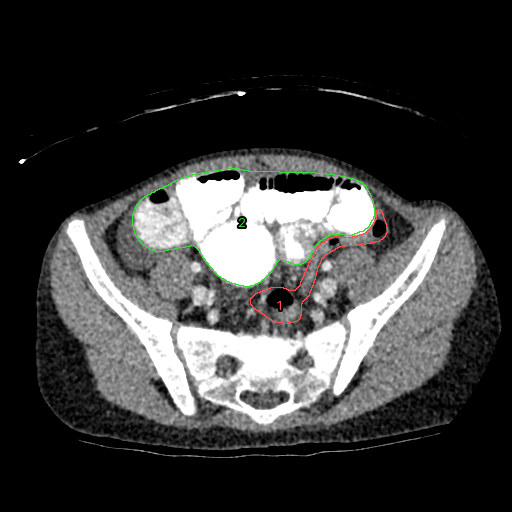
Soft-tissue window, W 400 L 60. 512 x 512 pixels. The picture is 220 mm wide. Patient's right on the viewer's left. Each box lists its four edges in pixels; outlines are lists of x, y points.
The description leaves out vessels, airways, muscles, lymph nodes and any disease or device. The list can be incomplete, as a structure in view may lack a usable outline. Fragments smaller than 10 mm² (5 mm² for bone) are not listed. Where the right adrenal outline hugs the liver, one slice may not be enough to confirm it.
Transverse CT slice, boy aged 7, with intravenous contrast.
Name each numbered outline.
1: large intestine
2: small intestine
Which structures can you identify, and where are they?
Small intestine: outline (227, 168) (315, 172) (353, 178) (362, 182) (371, 195) (373, 219) (363, 231) (327, 236) (301, 264) (280, 259) (264, 279) (250, 286) (231, 283) (218, 276) (193, 245) (155, 251) (138, 240) (132, 214) (144, 196) (185, 176). Large intestine at outline (377, 209) (381, 210) (386, 223) (387, 232) (385, 236) (375, 242) (340, 246) (326, 254) (317, 268) (309, 295) (301, 304) (301, 315) (297, 321) (275, 322) (252, 307) (250, 298) (257, 292) (270, 287) (294, 290) (300, 284) (315, 249) (322, 242) (333, 236) (351, 237) (364, 233) (376, 218). Bones: outline (74, 220) (83, 222) (90, 245) (105, 273) (120, 293) (145, 312) (171, 322) (170, 336) (174, 352) (183, 365) (189, 392) (193, 398) (194, 411) (191, 414) (185, 414) (174, 401) (136, 333) (92, 285) (67, 233) (68, 225); outline (336, 322) (346, 332) (328, 385) (307, 404) (265, 424) (247, 413) (201, 395) (198, 390) (201, 381) (191, 374) (177, 342) (181, 326) (228, 332) (234, 336) (240, 334) (255, 338) (265, 335) (303, 342) (308, 335) with a hole (302, 345) (315, 361) (315, 366) (308, 371) (296, 370) (286, 361) with a hole (223, 353) (234, 355) (243, 362) (228, 381) (212, 377) (213, 363) with a hole (260, 386) (284, 389) (290, 393) (290, 398) (270, 410) (254, 409) (239, 399) (243, 389) (253, 390); outline (441, 220) (444, 221) (443, 233) (423, 279) (380, 328) (343, 390) (338, 394) (334, 393) (335, 378) (350, 336) (348, 313) (387, 289) (407, 267) (432, 227). The skin surface is at outline (255, 147) (292, 148) (328, 156) (373, 176) (404, 196) (442, 203) (461, 217) (485, 258) (499, 305) (495, 343) (467, 398) (448, 420) (438, 426) (348, 444) (201, 451) (122, 442) (72, 428) (47, 402) (35, 368) (37, 284) (52, 236) (77, 210) (175, 164) (217, 152).